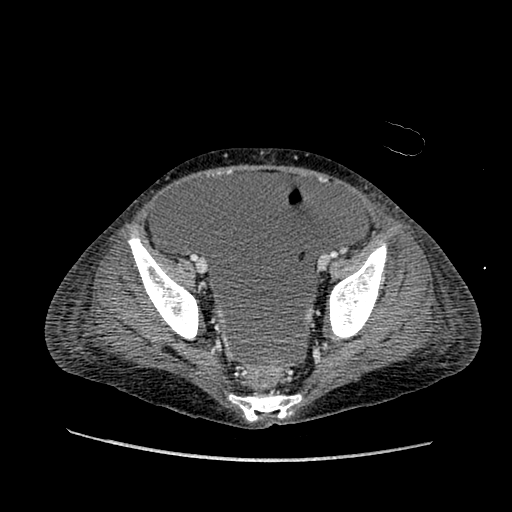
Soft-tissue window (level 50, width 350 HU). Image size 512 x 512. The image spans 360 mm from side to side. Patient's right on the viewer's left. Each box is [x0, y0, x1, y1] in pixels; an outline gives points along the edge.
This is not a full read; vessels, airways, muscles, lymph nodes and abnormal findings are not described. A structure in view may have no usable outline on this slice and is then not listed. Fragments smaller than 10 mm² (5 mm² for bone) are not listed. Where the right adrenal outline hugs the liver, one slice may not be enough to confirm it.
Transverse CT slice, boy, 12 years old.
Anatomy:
| Structure | Location |
|---|---|
| Large intestine | [287, 187, 301, 205] |
| Rectum | [247, 362, 283, 390] |
| Skeleton | outline 131,239 138,239 162,271 196,301 198,326 196,334 192,338 186,338 176,332 162,317 150,299 129,243; outline 231,395 241,396 244,398 252,397 258,399 276,396 299,395 301,398 299,401 289,406 285,410 286,414 283,417 278,416 281,411 279,408 271,411 260,411 255,409 253,413 256,416 256,418 250,420 242,411 240,411 234,406 232,403 233,401 230,398; outline 382,246 385,247 384,264 378,292 370,314 354,334 343,337 336,335 329,317 329,299 332,290 342,280 355,273 370,254 |
| Outer skin contour | outline 226,148 287,148 318,154 349,168 388,196 437,243 469,289 481,325 479,346 472,360 452,375 383,403 264,429 241,429 188,417 62,369 48,350 44,327 50,302 70,268 90,244 161,176 193,157 |